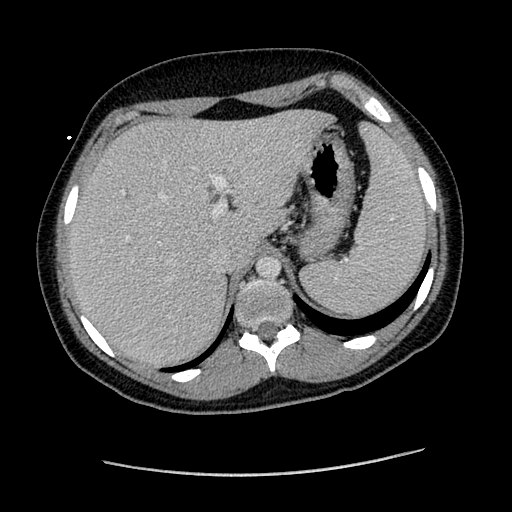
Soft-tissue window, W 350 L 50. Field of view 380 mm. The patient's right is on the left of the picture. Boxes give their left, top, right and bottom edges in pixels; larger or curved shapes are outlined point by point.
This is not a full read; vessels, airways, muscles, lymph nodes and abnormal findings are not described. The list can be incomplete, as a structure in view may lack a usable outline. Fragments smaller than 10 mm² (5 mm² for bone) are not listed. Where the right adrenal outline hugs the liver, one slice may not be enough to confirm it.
Axial CT, 16 y, boy, contrast-enhanced.
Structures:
[{"structure": "liver", "location": ["outline (291, 109) (325, 112) (335, 117) (305, 156) (283, 205) (284, 217) (226, 275) (221, 321) (211, 342) (195, 356) (173, 365) (146, 363) (123, 352) (86, 312) (76, 289) (70, 258) (76, 212) (90, 174) (106, 145) (126, 127) (150, 118) (242, 121)"]},
{"structure": "spinal canal", "location": ["left=258, top=322, right=276, bottom=339"]},
{"structure": "stomach", "location": ["outline (329, 130) (339, 134) (351, 162) (355, 179) (354, 194) (343, 229) (329, 254) (319, 261) (304, 261) (291, 246) (303, 232) (308, 218) (309, 197) (303, 179) (303, 168) (318, 139)"]},
{"structure": "left lung", "location": ["outline (419, 276) (422, 276) (422, 279) (415, 294) (406, 307) (397, 316) (381, 327) (363, 331) (361, 333) (340, 335) (338, 333) (326, 331) (319, 327) (301, 309) (297, 302) (300, 300) (316, 312) (329, 318) (335, 318) (337, 320) (361, 320) (377, 314) (391, 306) (408, 291)"]},
{"structure": "spleen", "location": ["outline (361, 122) (367, 122) (386, 134) (409, 162) (421, 194) (425, 237) (415, 271) (392, 299) (366, 311) (342, 312) (326, 307) (310, 295) (302, 284) (300, 272) (311, 264) (345, 260) (357, 245) (355, 235) (372, 172) (368, 148) (360, 131)"]},
{"structure": "bones", "location": ["left=64, top=187, right=77, bottom=222", "outline (82, 317) (84, 317) (97, 330) (105, 340) (113, 355) (106, 353) (91, 338) (84, 327) (81, 320)", "left=172, top=369, right=199, bottom=382", "outline (289, 325) (291, 325) (299, 333) (299, 338) (296, 341) (285, 346) (280, 351) (275, 359) (275, 365) (272, 371) (266, 359) (261, 354) (253, 350) (248, 350) (242, 347) (239, 343) (242, 336) (245, 333) (248, 333) (256, 336) (260, 343) (269, 348) (278, 340) (278, 332) (285, 329)", "left=344, top=336, right=374, bottom=349", "outline (371, 98) (375, 99) (386, 111) (389, 116) (389, 121) (383, 121) (377, 118) (365, 107) (366, 103)", "outline (430, 269) (433, 273) (428, 292) (419, 306) (414, 308) (418, 291)", "outline (419, 168) (422, 168) (426, 172) (433, 184) (436, 202) (434, 209) (425, 197) (419, 179)"]},
{"structure": "skin surface", "location": ["outline (249, 48) (317, 48) (348, 56) (365, 67) (423, 125) (443, 153) (459, 193) (463, 258) (457, 296) (447, 325) (430, 345) (356, 389) (247, 413) (191, 415) (164, 411) (123, 397) (84, 372) (70, 358) (56, 333) (40, 287) (36, 261) (38, 225) (52, 184) (75, 136) (94, 104) (106, 91) (126, 77) (165, 60)"]}]